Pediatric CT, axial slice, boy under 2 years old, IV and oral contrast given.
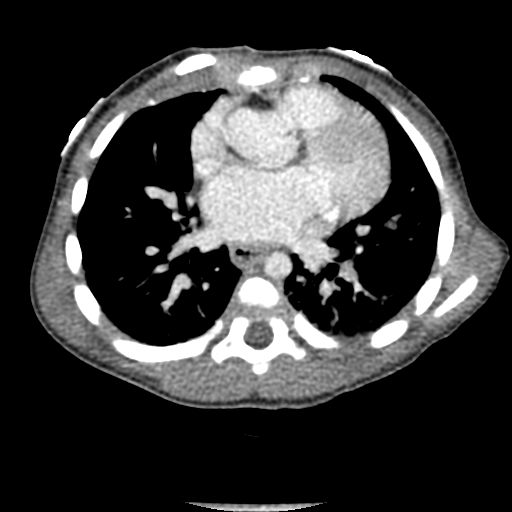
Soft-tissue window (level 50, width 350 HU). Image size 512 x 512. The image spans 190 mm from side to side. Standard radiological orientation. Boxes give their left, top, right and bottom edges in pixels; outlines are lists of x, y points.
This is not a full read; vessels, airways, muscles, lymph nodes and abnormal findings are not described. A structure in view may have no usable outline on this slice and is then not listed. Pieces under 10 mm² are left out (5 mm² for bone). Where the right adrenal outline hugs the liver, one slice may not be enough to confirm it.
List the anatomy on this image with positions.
Spinal canal: left=244, top=322, right=273, bottom=347. Right lung at outline (215, 91) (218, 93) (216, 97) (189, 131) (189, 188) (181, 195) (174, 189) (156, 184) (142, 188) (148, 198) (158, 200) (169, 211) (179, 230) (177, 238) (166, 251) (150, 244) (145, 246) (143, 253) (148, 257) (161, 255) (150, 276) (172, 272) (166, 296) (158, 304) (167, 316) (171, 315) (170, 309) (183, 292) (198, 287) (188, 272) (194, 253) (201, 255) (224, 248) (229, 262) (239, 273) (222, 311) (202, 332) (183, 338) (178, 336) (164, 344) (150, 342) (121, 328) (92, 291) (78, 237) (80, 214) (100, 158) (128, 119) (140, 110) (186, 94); left=179, top=197, right=185, bottom=212. Left lung at outline (329, 76) (342, 78) (361, 88) (390, 113) (421, 158) (439, 204) (435, 252) (427, 276) (394, 314) (379, 325) (364, 329) (321, 327) (292, 304) (285, 288) (285, 281) (296, 262) (317, 279) (315, 287) (322, 303) (339, 288) (338, 280) (349, 283) (356, 292) (362, 288) (356, 260) (363, 248) (358, 245) (350, 255) (340, 258) (340, 251) (328, 240) (337, 230) (353, 221) (356, 221) (355, 233) (367, 235) (372, 226) (362, 218) (383, 199) (392, 179) (390, 145) (381, 122) (364, 105) (328, 81) (326, 78). Heart at outline (298, 81) (330, 86) (378, 120) (387, 136) (390, 152) (390, 177) (384, 195) (372, 207) (333, 232) (310, 241) (277, 244) (229, 240) (214, 235) (204, 222) (194, 191) (191, 134) (195, 124) (227, 92). Esophagus: left=229, top=243, right=263, bottom=269. The bones are at left=66, top=236, right=81, bottom=272; left=71, top=179, right=87, bottom=211; left=75, top=286, right=98, bottom=323; outline (120, 114) (122, 115) (121, 122) (105, 147) (99, 154) (91, 156) (89, 152) (94, 146) (94, 143) (99, 135) (105, 127); outline (212, 335) (212, 337) (207, 341) (203, 350) (195, 356) (162, 362) (146, 362) (131, 358) (122, 353) (116, 345) (117, 342) (126, 340) (147, 346) (165, 347) (184, 344) (207, 337) (208, 338); outline (238, 317) (245, 318) (248, 321) (243, 334) (243, 341) (255, 350) (262, 350) (273, 341) (274, 333) (270, 322) (272, 318) (275, 318) (284, 322) (288, 329) (287, 336) (293, 342) (294, 346) (297, 349) (303, 350) (305, 354) (297, 359) (287, 352) (281, 352) (265, 361) (267, 369) (262, 373) (255, 373) (252, 369) (255, 364) (260, 364) (260, 361) (249, 362) (239, 356) (229, 356) (219, 363) (217, 362) (211, 356) (212, 350) (227, 336) (232, 322); left=238, top=66, right=273, bottom=86; left=239, top=277, right=278, bottom=306; left=293, top=314, right=334, bottom=347; left=372, top=321, right=406, bottom=347; outline (393, 109) (397, 110) (416, 129) (429, 146) (439, 167) (439, 172) (444, 186) (442, 189) (433, 179) (418, 149) (397, 119) (393, 112); left=416, top=277, right=440, bottom=314; outline (473, 275) (477, 281) (475, 287) (471, 292) (453, 307) (441, 315) (436, 316) (436, 309) (468, 278); left=438, top=209, right=454, bottom=264. Skin surface: outline (222, 46) (337, 48) (361, 54) (382, 66) (413, 92) (440, 122) (453, 144) (477, 211) (510, 244) (510, 266) (487, 300) (457, 329) (398, 371) (317, 405) (295, 409) (208, 409) (169, 401) (74, 356) (47, 332) (32, 304) (30, 275) (34, 253) (60, 157) (74, 127) (99, 100) (153, 62) (188, 48).